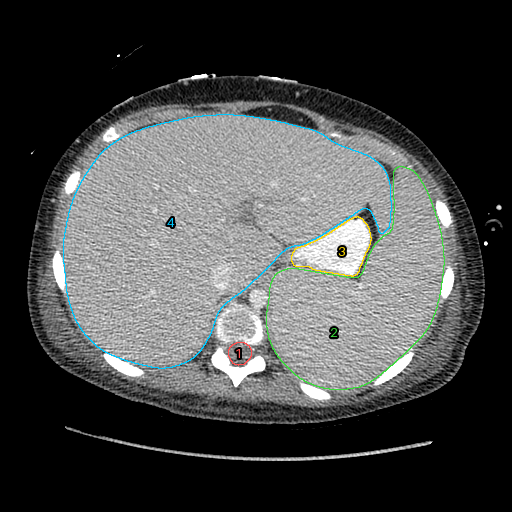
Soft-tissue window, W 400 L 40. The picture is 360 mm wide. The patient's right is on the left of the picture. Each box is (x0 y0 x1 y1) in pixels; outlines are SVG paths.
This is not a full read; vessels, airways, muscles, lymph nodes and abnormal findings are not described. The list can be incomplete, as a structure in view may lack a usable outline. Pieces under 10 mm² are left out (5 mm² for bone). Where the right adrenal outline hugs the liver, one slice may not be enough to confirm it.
CT, axial slice, female aged 12, with intravenous and oral contrast.
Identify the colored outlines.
1: vertebral canal
2: spleen
3: stomach
4: liver
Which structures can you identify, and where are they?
- Liver: outline M216 114L253 116L309 128L342 146L370 156L383 167L389 180V227L380 233L371 212L363 208L315 239L287 248L220 309L201 350L184 363L158 368L111 355L84 334L68 301L63 238L74 194L98 155L119 138L164 122Z
- Vertebral canal: (228 342 251 365)
- Spleen: outline M398 166L413 170L420 178L441 232L444 265L439 299L431 323L401 357L364 385L329 389L308 383L280 360L268 338L266 311L272 278L287 268L357 277L374 244L392 228L393 171Z
- Stomach: outline M356 216L362 218L367 224L371 237L369 247L357 274L351 276L315 270L308 266L293 265L291 255L295 248L320 238Z
- Bone: (52 252 64 289); (65 172 80 193); (103 128 118 141); outline M104 354H108L122 361L127 362L143 372L138 376H130L122 373L108 363L104 357Z; outline M219 347L222 349L228 358L229 364L233 367H243L256 356H260L263 358L265 366L260 371L249 373L235 386L231 378L224 371L217 368L212 363L211 358Z; (217 318 229 341); outline M253 315L257 316L261 323L262 337L259 341L255 343H247L242 338H239L245 336L249 339L256 332L254 329L256 326L254 320L251 317Z; outline M301 383L317 387L325 391L329 395V397L323 400L312 398L303 391L300 386Z; outline M410 352L413 354L411 359L401 371L388 380L380 384H375V381L383 373L398 360Z; (435 201 451 226); (441 267 454 297)
- Body surface (skin): outline M202 74L286 78L353 98L405 126L439 161L463 197L477 229L484 280L479 322L459 368L442 387L405 403L324 423H232L177 415L124 399L69 373L47 354L30 318L27 280L38 208L52 170L73 141L113 107L154 88Z